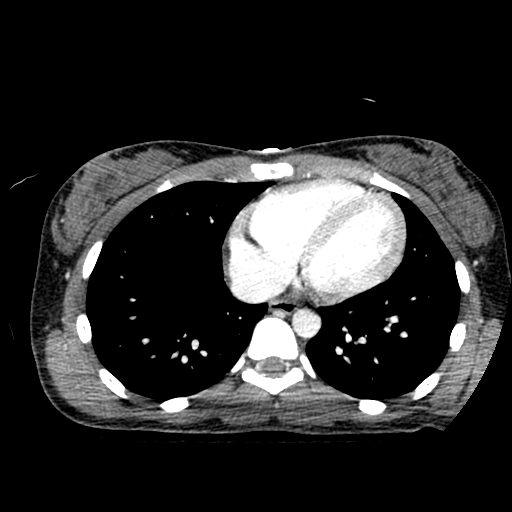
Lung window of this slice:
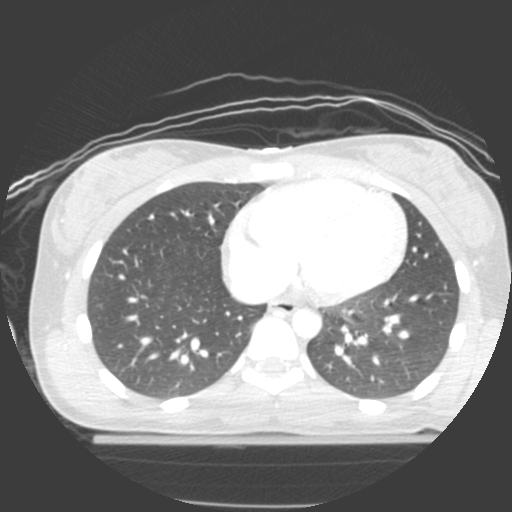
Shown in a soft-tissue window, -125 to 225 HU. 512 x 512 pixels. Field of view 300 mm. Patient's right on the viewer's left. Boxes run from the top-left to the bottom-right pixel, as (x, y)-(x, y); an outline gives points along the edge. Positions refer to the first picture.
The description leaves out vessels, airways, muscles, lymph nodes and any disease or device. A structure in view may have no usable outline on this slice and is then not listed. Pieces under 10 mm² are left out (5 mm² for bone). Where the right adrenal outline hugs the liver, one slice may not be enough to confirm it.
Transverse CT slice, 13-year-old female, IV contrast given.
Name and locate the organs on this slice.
Right breast: outline (154, 146) (183, 148) (188, 152) (189, 159) (110, 205) (98, 217) (79, 250) (69, 256) (62, 255) (52, 237) (52, 216) (75, 173) (98, 156)
Right lung: outline (192, 182) (256, 183) (263, 186) (230, 221) (219, 250) (221, 279) (230, 295) (242, 304) (266, 307) (251, 326) (249, 340) (243, 350) (217, 380) (187, 395) (153, 397) (127, 387) (100, 359) (88, 318) (88, 287) (105, 243) (122, 221) (151, 198) with a hole (145, 336) (152, 340) (142, 346) (139, 340) with a hole (193, 337) (197, 337) (200, 347) (208, 351) (206, 358) (189, 349) with a hole (176, 349) (189, 355) (187, 364) (182, 365) (169, 358)
Heart: outline (323, 177) (341, 178) (370, 192) (385, 192) (391, 197) (405, 224) (403, 253) (398, 264) (384, 280) (332, 304) (317, 305) (313, 302) (302, 284) (299, 263) (289, 284) (274, 297) (258, 303) (237, 298) (232, 293) (228, 277) (228, 232) (236, 216) (246, 205) (260, 199) (269, 188)
Spinal canal: (262, 356)-(284, 377)
Esophagus: (269, 300)-(297, 315)
Left lung: outline (396, 196) (408, 200) (421, 213) (449, 254) (459, 289) (457, 313) (443, 356) (412, 389) (388, 397) (359, 397) (330, 384) (315, 369) (306, 347) (322, 329) (324, 312) (339, 308) (347, 320) (355, 310) (348, 309) (345, 304) (388, 281) (403, 261) (408, 225) with a hole (393, 313) (400, 315) (400, 322) (387, 335) (381, 330) (383, 318) with a hole (344, 324) (354, 337) (366, 333) (368, 343) (365, 346) (345, 344) (339, 329) with a hole (402, 329) (410, 334) (404, 340) (397, 336) with a hole (337, 343) (344, 346) (353, 367) (333, 352)
Left breast: outline (364, 144) (412, 147) (427, 144) (446, 151) (491, 206) (495, 222) (493, 243) (482, 250) (466, 247) (434, 199) (419, 187) (370, 160) (358, 148)
Bones: (76, 315)-(91, 342); outline (97, 242) (101, 243) (99, 253) (90, 273) (86, 277) (84, 277) (82, 274) (84, 261) (88, 252); outline (102, 369) (110, 373) (123, 386) (123, 392) (125, 397) (116, 394) (102, 381) (99, 374) (100, 370); (158, 181)-(171, 191); (161, 398)-(187, 412); (232, 357)-(244, 371); outline (248, 368) (252, 369) (258, 374) (262, 374) (265, 377) (270, 378) (280, 378) (293, 368) (299, 368) (303, 373) (303, 377) (299, 381) (273, 394) (243, 379) (242, 372); (248, 317)-(297, 359); (251, 162)-(292, 179); (300, 355)-(314, 377); (359, 400)-(385, 414); outline (374, 173) (378, 174) (381, 177) (401, 188) (408, 196) (371, 183) (370, 178) (373, 176); outline (435, 373) (439, 375) (436, 384) (426, 394) (415, 399) (414, 395) (416, 388) (426, 378); (450, 323)-(465, 351); (456, 261)-(469, 292)
Skin surface: outline (376, 134) (416, 136) (450, 148) (486, 184) (503, 219) (510, 264) (510, 289) (503, 322) (477, 384) (444, 427) (243, 428) (231, 433) (218, 428) (96, 428) (70, 420) (52, 405) (42, 390) (30, 346) (30, 302) (44, 216) (56, 191) (77, 168) (107, 150) (149, 140) (189, 140) (271, 153) (315, 142)